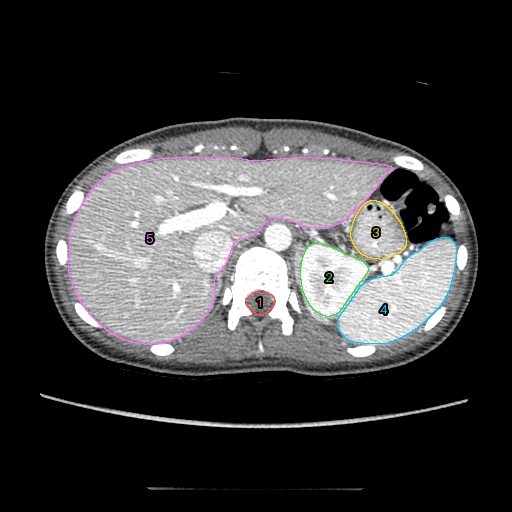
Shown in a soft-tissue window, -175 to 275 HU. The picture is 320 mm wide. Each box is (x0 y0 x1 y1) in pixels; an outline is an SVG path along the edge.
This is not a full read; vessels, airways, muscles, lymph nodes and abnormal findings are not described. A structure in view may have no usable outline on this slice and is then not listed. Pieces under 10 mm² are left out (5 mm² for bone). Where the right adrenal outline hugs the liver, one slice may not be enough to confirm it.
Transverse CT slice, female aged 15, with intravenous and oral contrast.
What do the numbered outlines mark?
1: spinal canal
2: left kidney
3: stomach
4: spleen
5: liver
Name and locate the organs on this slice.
The liver is at outline M212 156L248 160L317 157L385 164L392 168L370 195L338 224L309 227L271 217L256 233L238 239L214 279L215 294L209 310L183 335L169 341L144 344L112 334L84 308L69 276V235L80 206L97 182L123 166L158 158Z. Spinal canal: (246 290 275 315). Left kidney: outline M312 243L329 245L363 261L368 267L367 273L340 311L330 316L313 310L302 291L301 260L305 249Z. Spleen at outline M440 237L450 238L456 246L451 284L441 305L417 328L388 343H361L345 338L338 329L337 318L359 286L372 278L392 274L409 255Z. Stomach: outline M369 200H376L386 205L398 218L405 232V247L400 252L384 259L371 258L361 254L352 243L350 237V230L356 213Z. The large intestine is at outline M398 167L419 174L436 190L451 220L452 230L448 234L436 235L419 246L411 244L402 217L378 192L383 182Z. The bones are at (56 240 67 263); (66 191 83 213); (75 303 97 326); (116 149 150 163); (151 344 173 355); outline M254 247H266L272 250L281 257L287 268L288 287L295 294L299 307L296 310L290 303L286 304L293 321L291 332L287 335L282 331V322L270 316L275 303L273 296L262 289L253 291L245 298V304L250 313L240 317L233 329L228 326L231 304L222 301L224 292L233 284L232 277L239 257L246 250Z; (348 344 374 357); (395 156 422 169); (425 308 445 329); (445 196 459 215); (457 246 467 268). Skin surface: outline M225 118H293L352 128L414 150L451 181L463 198L473 222L477 240V272L463 314L435 348L412 362L370 373L303 375L270 371L172 375L105 359L74 335L54 303L44 260L48 223L64 190L97 157L130 138L173 124Z.